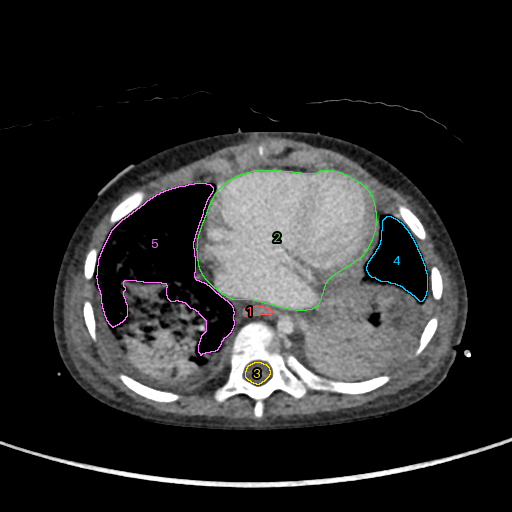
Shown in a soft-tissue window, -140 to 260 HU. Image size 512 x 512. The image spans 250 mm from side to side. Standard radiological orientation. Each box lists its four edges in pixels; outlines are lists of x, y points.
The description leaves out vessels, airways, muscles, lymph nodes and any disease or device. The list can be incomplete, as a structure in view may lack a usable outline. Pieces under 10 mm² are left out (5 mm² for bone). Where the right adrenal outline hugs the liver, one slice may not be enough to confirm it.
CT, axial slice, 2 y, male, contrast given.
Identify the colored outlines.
1: esophagus
2: heart
3: spinal canal
4: left lung
5: right lung
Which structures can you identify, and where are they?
- Spinal canal: outline (254, 362) (261, 362) (266, 364) (270, 370) (269, 376) (259, 384) (253, 383) (245, 377) (245, 371) (247, 366)
- Right lung: outline (194, 183) (213, 187) (193, 242) (194, 276) (227, 300) (234, 311) (231, 332) (217, 350) (201, 355) (198, 344) (206, 330) (206, 321) (184, 302) (170, 301) (165, 283) (125, 280) (123, 295) (127, 316) (112, 327) (104, 315) (96, 278) (102, 248) (111, 230) (122, 219) (156, 194)
- Left lung: outline (386, 216) (391, 216) (404, 225) (421, 255) (427, 273) (427, 291) (422, 301) (419, 301) (399, 285) (371, 277) (366, 270) (368, 261) (380, 243) (382, 220)
- Heart: outline (256, 170) (302, 173) (333, 170) (360, 182) (373, 198) (376, 225) (367, 250) (327, 281) (318, 305) (312, 309) (296, 310) (252, 299) (232, 299) (214, 288) (199, 269) (197, 238) (214, 194) (235, 176)
- Esophagus: left=242, top=305, right=272, bottom=316
- Skeleton: left=84, top=250, right=95, bottom=278; left=84, top=302, right=95, bottom=337; left=111, top=193, right=141, bottom=221; outline (122, 376) (126, 376) (154, 390) (170, 393) (177, 397) (171, 401) (157, 401) (154, 399) (147, 398) (128, 387) (122, 380); outline (250, 324) (260, 324) (271, 333) (264, 349) (270, 355) (276, 354) (281, 357) (285, 368) (303, 387) (304, 393) (301, 396) (296, 397) (283, 389) (277, 388) (260, 399) (244, 392) (234, 393) (222, 400) (217, 398) (218, 392) (230, 379) (233, 350) (238, 335) with a hole (252, 359) (267, 360) (272, 367) (273, 376) (262, 386) (254, 386) (241, 377) (244, 366); left=255, top=402, right=261, bottom=416; outline (291, 356) (314, 376) (326, 377) (337, 382) (357, 383) (384, 376) (387, 378) (387, 380) (381, 385) (362, 393) (322, 391) (320, 389) (312, 388) (303, 380) (297, 371) (289, 364) (288, 359); left=400, top=208, right=425, bottom=238; left=418, top=319, right=437, bottom=352; left=431, top=268, right=442, bottom=298
- Outer skin contour: outline (252, 130) (312, 132) (360, 146) (404, 174) (439, 215) (461, 266) (467, 314) (456, 359) (441, 382) (416, 403) (381, 417) (317, 427) (182, 427) (147, 421) (101, 403) (66, 368) (54, 334) (54, 291) (66, 247) (94, 199) (136, 163) (157, 152) (200, 138)